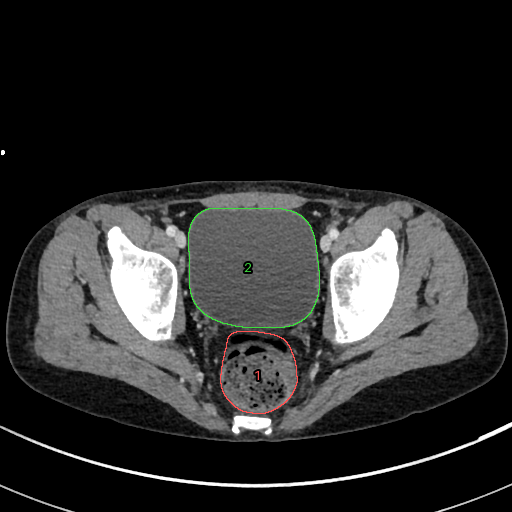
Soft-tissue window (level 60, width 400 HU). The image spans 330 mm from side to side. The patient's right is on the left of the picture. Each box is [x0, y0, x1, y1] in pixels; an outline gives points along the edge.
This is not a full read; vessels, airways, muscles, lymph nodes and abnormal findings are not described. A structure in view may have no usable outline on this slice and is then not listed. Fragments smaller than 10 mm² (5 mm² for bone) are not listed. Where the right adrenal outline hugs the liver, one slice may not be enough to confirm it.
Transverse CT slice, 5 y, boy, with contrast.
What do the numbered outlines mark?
1: rectum
2: urinary bladder
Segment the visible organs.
Urinary bladder: outline 208,208 282,208 296,212 308,222 316,245 319,289 315,304 304,319 284,327 242,327 212,319 196,306 189,288 188,232 194,217; 59.0 cm²
Rectum: outline 236,331 274,334 283,338 291,349 297,382 290,397 271,411 242,411 222,391 220,374 226,342 228,336; 22.0 cm²
Bones: outline 114,226 135,246 158,253 169,260 176,270 174,314 170,323 170,336 166,339 150,340 145,337 127,318 116,299 110,278 113,259 107,243 108,232; [232, 416, 270, 433]; outline 386,228 393,233 397,243 398,282 392,304 369,334 358,340 339,342 336,340 331,303 332,265 344,254 362,251 371,246
Skin surface: outline 208,180 293,180 379,190 414,198 442,212 474,241 495,280 510,328 510,347 500,368 480,387 428,411 338,437 285,444 212,443 149,433 79,411 38,393 24,383 8,357 6,318 16,268 35,234 61,213 101,194